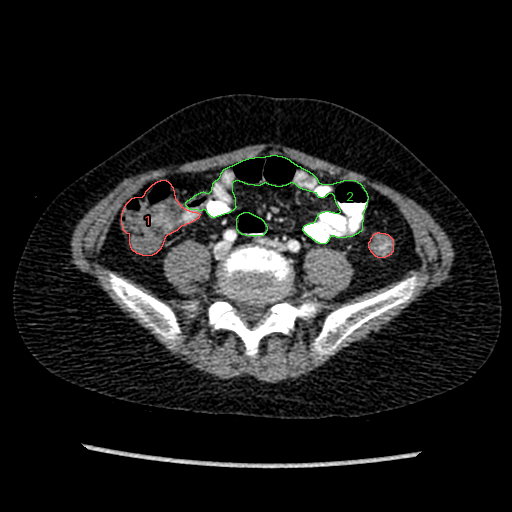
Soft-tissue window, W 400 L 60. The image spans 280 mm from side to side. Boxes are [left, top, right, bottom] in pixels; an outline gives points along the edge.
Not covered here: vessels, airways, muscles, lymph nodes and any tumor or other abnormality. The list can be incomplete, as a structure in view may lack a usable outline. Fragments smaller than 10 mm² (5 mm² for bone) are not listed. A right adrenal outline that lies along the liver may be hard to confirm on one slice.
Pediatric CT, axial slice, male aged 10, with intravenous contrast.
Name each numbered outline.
1: large intestine
2: small intestine
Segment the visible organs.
Small intestine: outline 270,155 289,159 312,173 322,184 343,180 360,183 368,196 362,230 352,236 333,235 326,243 312,239 302,230 303,226 312,223 319,213 338,213 339,208 331,193 318,197 315,192 302,189 292,182 275,186 265,182 254,185 236,180 232,183 236,207 215,217 204,209 190,209 185,205 194,195 203,191 208,193 223,169 248,158; [236, 212, 267, 236]
Large intestine: outline 160,180 166,180 171,184 175,198 182,207 200,215 168,234 156,253 142,255 131,249 129,234 122,228 121,213 131,198 141,197 152,184; [368, 232, 393, 257]
Bones: outline 111,275 130,284 166,306 175,318 175,322 180,332 177,335 180,338 174,343 170,340 165,340 154,329 152,323 143,319 134,309 128,306 112,288 112,283 110,281 112,278; outline 216,302 226,302 229,304 232,308 230,311 233,312 250,331 255,330 265,323 273,313 271,308 276,304 286,303 298,310 304,305 312,305 314,309 309,315 297,315 293,320 292,327 289,328 286,333 273,331 262,336 257,343 255,353 250,355 247,353 248,350 245,342 235,331 227,328 215,328 215,325 210,323 209,309; [225, 246, 287, 280]; outline 414,276 416,284 413,292 406,300 363,322 343,338 332,351 324,355 315,352 316,339 322,332 326,319 333,312 348,305 375,297
Skin surface: outline 230,94 310,98 352,110 408,148 469,210 485,236 494,261 501,319 488,358 467,381 436,397 373,415 270,419 192,413 121,401 64,381 35,359 16,325 13,290 22,252 44,210 73,181 167,116 195,102